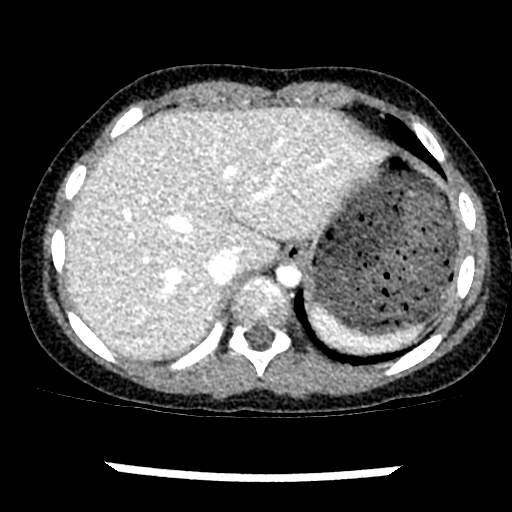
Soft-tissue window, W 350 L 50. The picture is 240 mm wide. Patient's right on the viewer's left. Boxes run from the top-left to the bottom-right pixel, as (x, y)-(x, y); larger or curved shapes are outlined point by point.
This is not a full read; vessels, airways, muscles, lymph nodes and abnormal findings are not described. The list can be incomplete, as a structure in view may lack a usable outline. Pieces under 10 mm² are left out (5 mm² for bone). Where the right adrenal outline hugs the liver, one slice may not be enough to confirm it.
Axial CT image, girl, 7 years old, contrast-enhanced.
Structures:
Spinal canal: (249, 327)-(270, 345). Left lung at (296, 296)-(305, 320); outline (389, 117) (393, 117) (398, 120) (419, 141) (434, 160) (436, 164) (435, 166) (431, 165) (427, 161) (405, 147) (398, 140) (388, 124). The esophagus is at (281, 242)-(304, 262). Liver at outline (174, 106) (203, 109) (329, 108) (349, 114) (394, 147) (366, 163) (348, 180) (310, 236) (284, 241) (271, 263) (235, 279) (225, 292) (209, 327) (196, 343) (171, 357) (138, 360) (110, 346) (78, 307) (68, 280) (68, 236) (78, 200) (107, 153) (143, 119). Spleen at outline (313, 307) (317, 308) (326, 318) (344, 332) (359, 340) (383, 339) (409, 332) (420, 326) (423, 326) (423, 328) (408, 345) (401, 349) (372, 355) (349, 353) (331, 346) (320, 337) (310, 319) (310, 310). Stomach at outline (392, 150) (402, 150) (416, 157) (450, 191) (461, 226) (457, 279) (448, 304) (430, 321) (393, 335) (360, 338) (336, 324) (312, 302) (308, 253) (324, 216) (351, 179) (369, 163). Bones: (51, 230)-(65, 271); (65, 166)-(86, 198); outline (70, 312) (76, 315) (96, 335) (112, 355) (114, 360) (113, 361) (109, 361) (97, 354) (79, 338) (71, 326) (68, 316); outline (132, 108) (138, 108) (141, 110) (141, 118) (125, 131) (113, 137) (111, 133) (117, 121); outline (218, 322) (221, 325) (222, 330) (215, 347) (209, 353) (191, 365) (179, 369) (173, 368) (172, 365) (197, 347) (210, 334) (216, 323); outline (237, 327) (246, 328) (242, 334) (247, 343) (247, 347) (257, 352) (266, 351) (272, 346) (272, 343) (277, 334) (275, 330) (284, 333) (289, 338) (290, 341) (288, 346) (283, 351) (277, 353) (267, 363) (261, 375) (258, 375) (253, 363) (243, 354) (237, 352) (230, 346) (230, 340) (234, 333) (234, 330); (258, 306)-(267, 315); (260, 283)-(280, 302); outline (437, 335) (441, 337) (439, 343) (433, 351) (421, 361) (397, 373) (386, 373) (395, 363) (407, 353) (433, 336); outline (414, 124) (420, 124) (428, 130) (435, 138) (443, 153) (443, 159) (439, 160) (436, 158) (424, 145) (418, 137); (457, 256)-(474, 297); (458, 192)-(475, 229). Skin surface at outline (189, 64) (364, 68) (406, 82) (441, 112) (483, 165) (510, 221) (510, 301) (491, 348) (469, 373) (437, 392) (362, 409) (319, 414) (220, 413) (161, 408) (109, 396) (74, 377) (47, 354) (28, 321) (20, 286) (22, 232) (34, 193) (59, 150) (112, 95) (145, 74).